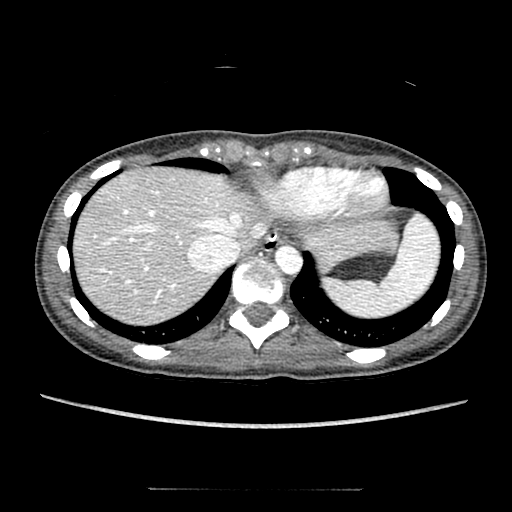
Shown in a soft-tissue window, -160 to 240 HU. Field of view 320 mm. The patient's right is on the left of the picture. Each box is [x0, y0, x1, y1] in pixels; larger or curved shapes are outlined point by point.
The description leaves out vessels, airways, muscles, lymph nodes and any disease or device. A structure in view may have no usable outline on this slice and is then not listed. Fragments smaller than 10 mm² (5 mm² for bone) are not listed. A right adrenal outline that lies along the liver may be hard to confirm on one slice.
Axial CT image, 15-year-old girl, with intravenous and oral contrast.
Anatomy:
Spinal canal: [246, 301, 271, 323]
Right lung: outline 109,176 110,177 93,192 84,205 77,220 73,232 71,247 69,248 68,237 70,232 70,224 74,213 82,199 101,180; outline 229,267 232,268 230,293 219,316 199,332 169,344 139,343 106,331 91,318 72,290 73,271 87,296 107,314 129,324 154,324 189,307; [165, 156, 226, 173]
Left lung: outline 386,168 412,174 435,195 453,225 455,244 447,291 430,317 402,337 373,344 359,341 355,333 350,336 346,329 338,328 337,333 322,330 296,306 290,288 308,254 317,287 331,305 350,318 383,320 407,310 426,295 442,261 440,232 423,211 393,201 384,174
Heart: outline 301,167 376,169 386,181 389,198 379,210 359,210 329,218 292,218 274,212 262,201 262,188
Esophagus: [259, 228, 282, 252]
Liver: outline 144,166 219,174 265,211 271,217 271,223 256,243 255,250 229,265 190,306 155,323 134,324 106,314 86,295 76,273 73,238 80,215 92,195 122,172; outline 374,217 389,218 396,223 399,242 395,254 384,251 363,253 337,263 322,274 315,257 301,246 298,236 300,230
Spleen: outline 418,212 432,223 440,244 437,269 426,290 406,307 382,317 360,317 341,309 326,293 322,281 326,277 343,282 367,279 380,284 394,265 407,222
Bones: [57, 246, 69, 270]; [64, 192, 80, 215]; outline 72,298 74,298 86,311 91,323 90,325 81,320 75,313 70,303 70,300; outline 115,160 119,162 119,165 114,171 97,178 93,178 91,176 92,173 99,167; [134, 345, 167, 359]; [201, 148, 207, 155]; outline 237,310 241,310 242,314 248,323 257,328 269,322 279,310 282,310 287,315 288,322 284,327 270,334 258,347 256,347 243,332 230,324 230,317; outline 243,264 249,265 244,274 257,282 260,286 271,288 275,284 277,284 281,287 281,295 276,301 268,303 261,300 256,300 251,303 242,303 236,298 233,291 233,277 236,270; [348, 348, 384, 363]; outline 417,169 423,170 433,176 438,181 440,187 438,189 433,189 423,183 418,178 416,173; [432, 301, 449, 324]; [447, 202, 461, 223]; [454, 245, 463, 268]
Skin surface: outline 192,130 229,130 251,134 289,130 347,132 383,140 437,167 470,200 485,242 485,289 469,327 436,357 398,373 366,379 213,381 169,377 126,371 82,352 52,324 36,288 36,245 50,203 79,168 101,154 138,140